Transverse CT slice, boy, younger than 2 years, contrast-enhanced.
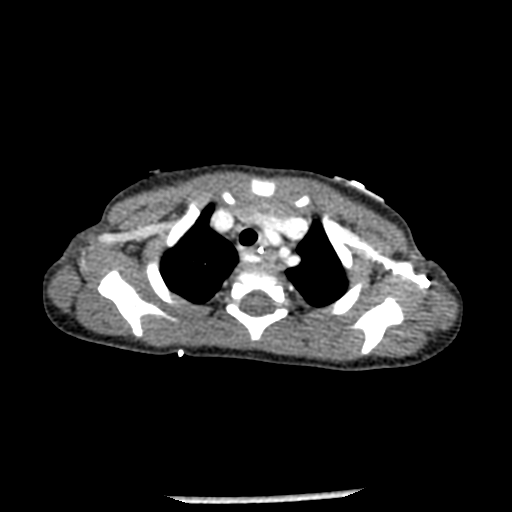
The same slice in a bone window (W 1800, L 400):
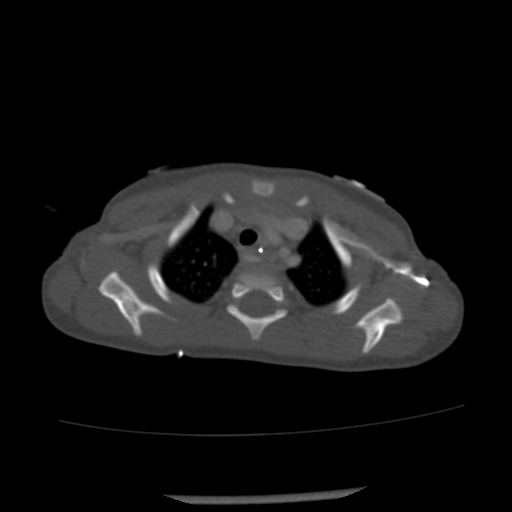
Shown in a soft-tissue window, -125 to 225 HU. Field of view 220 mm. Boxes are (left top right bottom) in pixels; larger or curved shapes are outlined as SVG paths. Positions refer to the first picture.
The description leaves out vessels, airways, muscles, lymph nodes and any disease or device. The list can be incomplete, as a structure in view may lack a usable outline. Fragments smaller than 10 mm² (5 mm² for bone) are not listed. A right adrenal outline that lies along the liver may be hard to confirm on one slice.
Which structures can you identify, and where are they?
[{"structure": "right lung", "location": ["outline M208 208L210 210L207 217L208 228L232 247L236 261L207 298L194 301L167 284L162 274V265L165 257L179 244Z"]},
{"structure": "spinal canal", "location": ["(242 290 271 315)"]},
{"structure": "esophagus", "location": ["(250 244 275 262)"]},
{"structure": "left lung", "location": ["outline M316 223L335 253L345 279V288L342 293L337 298L321 305L312 304L306 300L287 274L288 270L300 263L301 255L298 247Z"]},
{"structure": "skeleton", "location": ["outline M114 270L134 290L141 300L155 306L164 314L145 313L141 315L139 317L141 328L140 335H136L134 333L131 325L121 314L115 303L111 299L102 295L98 290L101 281Z", "(147 263 171 302)", "(167 204 199 245)", "outline M230 304H234L241 312L251 317H262L269 314H273L278 309L286 310V314L283 317L267 325L257 339H252L249 330L226 309L227 306Z", "outline M258 270L265 271L275 280L274 284L281 287L284 297L282 302H277L260 288H254L250 290L239 299H235L232 296L231 292L233 285L237 282H241L239 277L244 273Z", "(252 180 274 195)", "outline M325 220L327 221V224L336 233L339 239V243L350 252L352 263L349 267H347L342 262L330 241L324 227Z", "(333 284 360 314)", "outline M388 297L393 298L399 306L403 318L399 323L387 326L381 339L368 352L363 353L362 348L365 341V333L361 328H357L354 326L366 312L381 304Z"]},
{"structure": "outer skin contour", "location": ["outline M206 164H251L307 170L346 178L374 192L403 219L419 247L455 285L461 300V321L453 339L436 355L420 363L387 369L342 371L248 359L140 353L86 341L59 328L44 305V280L68 243L93 222L117 194L141 178L162 170Z"]}]